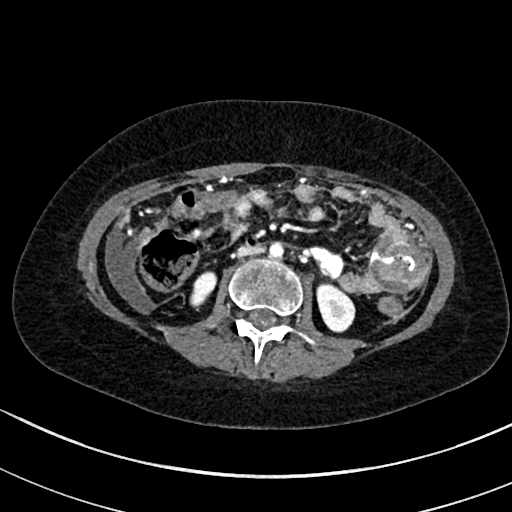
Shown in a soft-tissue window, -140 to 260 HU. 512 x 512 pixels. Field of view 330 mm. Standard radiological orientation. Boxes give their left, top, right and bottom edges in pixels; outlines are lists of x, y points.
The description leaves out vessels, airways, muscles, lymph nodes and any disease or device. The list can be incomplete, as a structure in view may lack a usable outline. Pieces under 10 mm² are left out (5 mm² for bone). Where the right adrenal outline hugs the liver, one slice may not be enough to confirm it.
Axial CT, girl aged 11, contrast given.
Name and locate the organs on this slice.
Spinal canal: left=249, top=309, right=275, bottom=329. Duodenum at left=245, top=234, right=258, bottom=246. Small intestine at left=188, top=228, right=215, bottom=239; outline (256, 189) (263, 190) (272, 199) (274, 208) (285, 208) (291, 215) (294, 215) (297, 214) (299, 210) (306, 213) (313, 207) (318, 206) (323, 210) (324, 217) (316, 221) (288, 217) (271, 218) (269, 210) (254, 204) (251, 207) (250, 212) (242, 218) (244, 221) (248, 222) (249, 224) (247, 228) (238, 238) (232, 240) (229, 237) (229, 232) (224, 229) (222, 214) (229, 210) (240, 197); left=293, top=184, right=315, bottom=203; outline (377, 202) (415, 239) (425, 258) (427, 273) (423, 282) (411, 291) (395, 293) (382, 290) (352, 294) (322, 274) (309, 249) (319, 247) (339, 255) (343, 261) (342, 274) (365, 274) (373, 246) (383, 235) (381, 227) (373, 226) (368, 221) (370, 210); left=332, top=187, right=355, bottom=201; 31.5 cm². Large intestine: outline (163, 228) (172, 230) (180, 238) (193, 240) (199, 250) (198, 262) (192, 274) (177, 288) (169, 292) (159, 292) (150, 287) (141, 277) (138, 268) (138, 254) (142, 242); left=168, top=188, right=237, bottom=220; left=378, top=296, right=402, bottom=315; 20.4 cm². The right kidney is at left=189, top=270, right=217, bottom=306; 2.7 cm². Left kidney at left=316, top=284, right=355, bottom=332; 5.8 cm². Bones at outline (269, 259) (290, 268) (299, 277) (301, 283) (301, 302) (293, 312) (287, 315) (280, 315) (265, 306) (243, 309) (232, 299) (228, 289) (233, 274) (245, 264) (252, 260); outline (240, 319) (249, 322) (261, 332) (271, 327) (277, 327) (281, 325) (293, 328) (294, 331) (286, 332) (279, 341) (274, 339) (268, 340) (264, 344) (261, 351) (261, 355) (258, 361) (256, 362) (255, 346) (253, 341) (248, 336) (241, 336) (238, 333) (236, 321); left=298, top=332, right=313, bottom=343. The skin surface is at outline (228, 99) (295, 100) (367, 112) (411, 132) (451, 167) (481, 213) (510, 296) (510, 338) (489, 369) (462, 387) (366, 421) (316, 429) (228, 429) (148, 413) (62, 377) (32, 355) (14, 322) (14, 275) (36, 222) (58, 189) (90, 155) (133, 124) (170, 108).